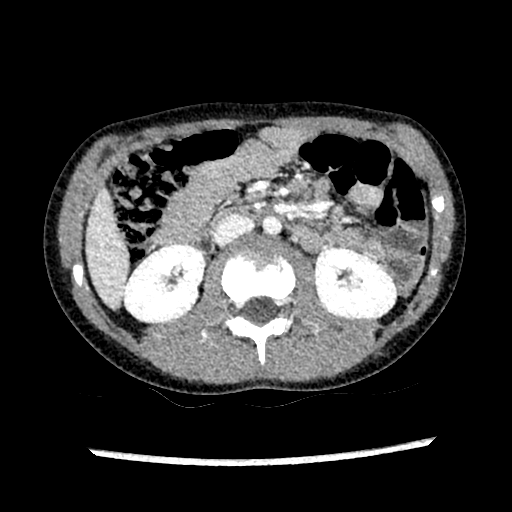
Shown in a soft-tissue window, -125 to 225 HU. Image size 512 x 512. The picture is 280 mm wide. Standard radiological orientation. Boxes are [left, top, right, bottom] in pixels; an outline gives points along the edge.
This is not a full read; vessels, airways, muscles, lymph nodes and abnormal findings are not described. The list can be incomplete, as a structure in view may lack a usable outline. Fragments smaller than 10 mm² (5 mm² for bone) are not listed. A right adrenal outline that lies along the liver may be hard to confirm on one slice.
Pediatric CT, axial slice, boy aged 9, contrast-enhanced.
On this slice:
- Spinal canal: [241, 296, 277, 326]
- Liver: outline 102,187 109,198 113,222 127,257 127,273 120,304 116,308 109,307 98,294 92,281 86,253 88,219 96,195
- Duodenum: outline 239,205 247,205 256,210 267,210 268,212 260,218 253,218 239,211 229,211 221,215 213,226 213,250 210,253 205,253 193,242 207,223 220,210 227,207
- Small intestine: outline 266,126 331,127 365,132 387,142 412,166 427,195 429,229 427,239 418,246 417,264 400,294 392,277 373,259 356,249 332,245 312,254 304,250 286,225 288,222 303,222 316,231 323,231 348,228 364,221 349,204 335,195 292,198 288,182 309,167 301,158 286,163 271,177 255,179 247,184 248,192 261,192 259,201 231,204 223,200 189,242 173,241 150,251 150,242 160,230 170,200 192,180 188,169 230,158 244,140 255,136
- Large intestine: outline 222,127 234,128 241,134 235,151 229,157 206,160 186,168 190,175 188,183 167,202 159,227 148,242 145,256 130,266 114,220 107,188 108,176 131,152 156,146 177,136; outline 424,243 427,244 428,248 425,265 416,285 412,291 406,297 404,297 402,294 403,290 418,266 419,249
- Right kidney: outline 171,244 194,246 203,257 197,300 189,311 175,319 142,321 133,316 124,305 126,285 133,271 151,253
- Left kidney: outline 331,248 357,252 389,276 395,289 394,301 389,309 371,317 341,317 326,309 317,293 315,268 318,254
- Bones: [73, 265, 82, 285]; outline 238,255 245,260 252,260 257,272 269,264 276,266 280,258 285,260 292,269 295,281 293,288 284,300 279,300 281,303 278,304 275,298 268,295 255,295 249,297 238,306 230,298 222,287 221,279 226,263; outline 236,317 243,318 258,327 264,326 273,319 280,317 290,321 290,323 285,328 285,330 280,334 271,334 266,338 264,361 262,363 258,356 256,343 248,336 241,336 235,334 227,325 226,322 228,320; [432, 196, 444, 211]
- Skin surface: outline 291,101 343,103 398,113 418,122 439,143 457,177 465,210 461,268 445,307 427,331 397,360 369,377 336,389 257,389 222,395 191,395 155,387 122,371 104,358 73,326 58,303 48,278 43,245 44,221 52,190 65,164 90,135 120,120 200,103